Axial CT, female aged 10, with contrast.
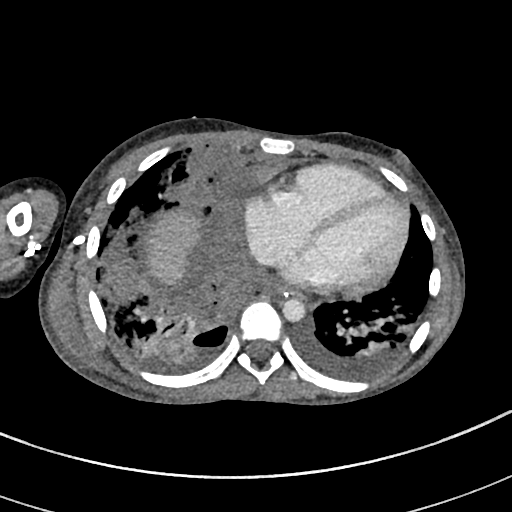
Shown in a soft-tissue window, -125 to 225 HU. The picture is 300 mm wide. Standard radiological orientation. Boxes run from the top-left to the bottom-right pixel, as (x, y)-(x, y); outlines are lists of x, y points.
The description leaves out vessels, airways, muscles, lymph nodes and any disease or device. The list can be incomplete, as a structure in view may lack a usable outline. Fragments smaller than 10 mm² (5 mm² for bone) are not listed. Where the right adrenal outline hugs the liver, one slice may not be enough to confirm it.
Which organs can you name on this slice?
Spinal canal, right lung, left lung, heart, esophagus, left nipple region and liver.
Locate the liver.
Outline (175, 208) (185, 208) (194, 213) (201, 222) (202, 235) (189, 258) (183, 278) (176, 285) (168, 286) (155, 281) (148, 271) (145, 257) (145, 236) (149, 225) (157, 216); 11.6 cm².
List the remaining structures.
Spinal canal: outline (255, 340) (262, 340) (268, 342) (271, 345) (271, 356) (264, 362) (259, 363) (253, 360) (247, 352) (247, 345) (251, 341)
Right lung: outline (168, 156) (172, 157) (172, 161) (159, 171) (159, 178) (155, 184) (157, 190) (155, 195) (157, 197) (158, 204) (147, 210) (143, 208) (143, 203) (133, 203) (127, 210) (127, 214) (124, 218) (115, 224) (112, 221) (111, 216) (117, 210) (116, 205) (121, 196) (132, 187) (147, 170); 4.8 cm²
Left lung: outline (328, 337) (334, 337) (341, 341) (345, 347) (351, 349) (350, 352) (345, 354) (337, 353) (328, 348) (322, 341); outline (414, 212) (419, 217) (421, 227) (431, 247) (431, 270) (427, 280) (427, 296) (418, 311) (406, 309) (402, 303) (394, 303) (388, 313) (382, 313) (368, 301) (368, 298) (392, 284) (395, 281) (394, 278) (398, 279) (396, 271) (410, 237) (410, 221); 11.0 cm²
Heart: outline (317, 163) (338, 164) (367, 176) (397, 196) (407, 210) (406, 237) (393, 273) (385, 284) (365, 295) (341, 299) (315, 295) (266, 269) (255, 261) (250, 252) (245, 229) (245, 206) (250, 197) (281, 175); 58.7 cm²
Esophagus: outline (278, 287) (289, 287) (295, 289) (305, 294) (307, 297) (307, 301) (303, 303) (299, 299) (295, 298) (288, 300) (279, 300) (276, 297) (276, 289); 1.2 cm²
Left nipple region: outline (395, 149) (400, 150) (410, 162) (413, 171) (413, 175) (411, 177) (405, 175) (395, 163) (392, 157) (392, 153); 1.2 cm²
Bones: outline (21, 202) (27, 202) (30, 206) (31, 225) (30, 228) (24, 234) (16, 236) (11, 232) (6, 221) (6, 216) (14, 206); outline (93, 227) (96, 227) (99, 232) (99, 242) (96, 252) (91, 257) (88, 257) (86, 253) (86, 246) (88, 242) (88, 235); outline (91, 291) (96, 295) (105, 317) (105, 329) (103, 331) (97, 326) (90, 309) (89, 293); (107, 178)-(125, 203); (139, 148)-(167, 170); outline (233, 336) (235, 336) (237, 339) (238, 348) (227, 365) (215, 377) (189, 386) (170, 387) (152, 383) (145, 379) (142, 375) (142, 373) (145, 372) (157, 375) (179, 376) (201, 370) (212, 363) (224, 352); outline (276, 352) (279, 353) (283, 361) (266, 378) (263, 383) (260, 383) (258, 378) (238, 361) (238, 357) (244, 353) (249, 358) (249, 364) (251, 368) (258, 372) (267, 371) (271, 367) (270, 360); outline (260, 302) (268, 304) (274, 310) (280, 321) (279, 333) (275, 339) (267, 339) (264, 337) (256, 337) (249, 339) (243, 337) (244, 330) (241, 327) (242, 316) (251, 305); outline (265, 138) (272, 140) (289, 141) (293, 145) (292, 148) (286, 153) (273, 153) (266, 151) (263, 148) (261, 142); outline (286, 339) (289, 341) (297, 355) (310, 368) (316, 372) (326, 377) (340, 381) (362, 383) (365, 384) (366, 387) (355, 392) (338, 392) (316, 385) (313, 382) (303, 378) (299, 374) (284, 350) (283, 344); (382, 168)-(406, 190); outline (425, 322) (429, 324) (428, 333) (420, 346) (416, 350) (412, 351) (410, 348) (410, 342) (419, 327); (422, 214)-(435, 239); (429, 269)-(440, 295)
Skin surface: outline (181, 118) (215, 118) (288, 134) (345, 132) (386, 144) (410, 160) (451, 220) (465, 270) (465, 292) (459, 318) (443, 345) (417, 373) (378, 395) (330, 405) (235, 399) (184, 405) (141, 401) (93, 383) (58, 356) (42, 328) (33, 287) (1, 298) (1, 184) (20, 178) (40, 177) (71, 192) (125, 140) (152, 126)